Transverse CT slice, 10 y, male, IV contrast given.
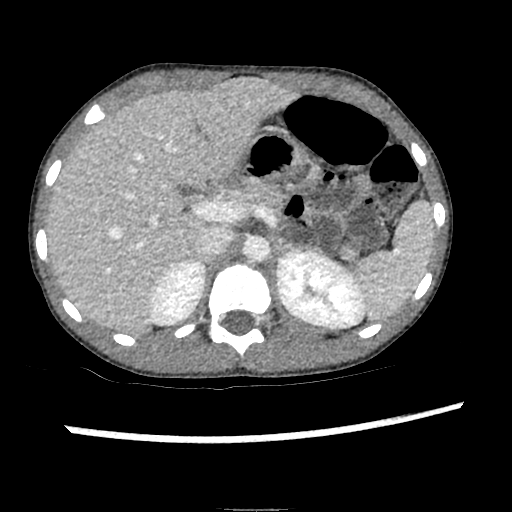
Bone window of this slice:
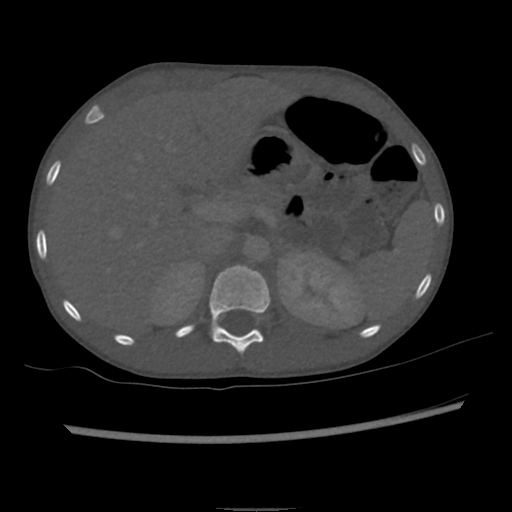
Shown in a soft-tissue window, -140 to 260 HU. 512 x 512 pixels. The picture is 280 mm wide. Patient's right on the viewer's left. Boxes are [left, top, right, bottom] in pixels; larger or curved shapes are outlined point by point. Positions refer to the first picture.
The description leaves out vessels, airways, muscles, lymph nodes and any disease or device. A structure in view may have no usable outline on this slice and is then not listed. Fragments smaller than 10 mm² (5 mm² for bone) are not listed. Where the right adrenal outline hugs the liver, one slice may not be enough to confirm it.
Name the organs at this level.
Liver, right kidney, gallbladder, stomach, spinal canal, pancreas, small intestine, left kidney, large intestine and spleen.
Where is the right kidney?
Outline 191,259 201,261 206,269 203,291 195,308 185,320 175,325 164,326 154,323 149,314 149,293 154,280 168,265.
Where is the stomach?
Outline 270,130 291,138 304,151 307,160 299,175 284,185 266,183 257,176 248,176 241,181 238,187 223,188 221,186 231,175 249,142 256,135.
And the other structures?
- Liver: outline 242,77 261,78 296,92 298,97 257,122 243,151 218,187 207,189 191,181 179,181 175,185 182,199 199,198 190,204 189,210 203,221 203,226 186,258 165,264 152,279 146,300 151,330 145,335 133,335 93,322 65,293 54,273 48,252 50,205 69,158 94,128 140,98 205,90
- Gallbladder: [176, 183, 199, 197]
- Spinal canal: outline 234,310 244,310 248,312 253,318 253,324 251,328 241,335 236,335 230,332 222,325 222,320 226,317 227,313
- Pancreas: outline 251,177 258,178 265,185 276,185 280,188 283,197 283,205 281,209 275,210 264,206 248,205 242,201 227,199 223,196 222,193 224,190 236,190 242,185 244,180; [339, 244, 358, 260]
- Small intestine: outline 317,163 331,168 364,168 388,232 383,246 363,256 348,243 338,246 336,257 303,248 289,249 279,256 273,253 269,231 277,226 284,207 283,189 291,189 306,167
- Left kidney: outline 295,250 328,256 353,276 366,301 365,313 358,323 345,328 322,327 296,318 284,307 277,290 276,267 284,254
- Large intestine: outline 303,93 340,100 373,114 389,127 387,143 400,143 409,150 421,175 423,191 407,205 394,227 381,213 364,165 329,165 284,124 283,110
- Spleen: outline 418,200 426,200 432,211 433,246 429,262 416,288 396,312 388,317 370,320 367,318 366,295 348,264 373,252 391,252 394,248 393,237 404,213
- Bones: [35, 229, 47, 259]; [46, 160, 61, 185]; [62, 299, 81, 321]; [84, 104, 104, 124]; [113, 333, 134, 346]; [175, 324, 194, 338]; outline 235,265 245,266 252,271 259,272 266,281 270,298 269,305 262,313 255,314 245,309 231,309 225,312 224,318 218,323 230,333 238,336 246,334 254,328 260,332 263,341 251,343 242,354 226,342 215,342 210,334 212,315 209,300 214,281 220,272; [359, 323, 381, 338]; [411, 143, 426, 165]; [414, 273, 431, 299]; [433, 202, 445, 226]
- Skin surface: outline 166,62 321,66 344,70 382,90 427,141 441,167 451,201 449,255 439,286 426,309 379,354 348,369 303,377 159,379 137,375 104,361 75,340 56,320 34,274 28,245 30,201 40,163 58,132 96,93 132,70